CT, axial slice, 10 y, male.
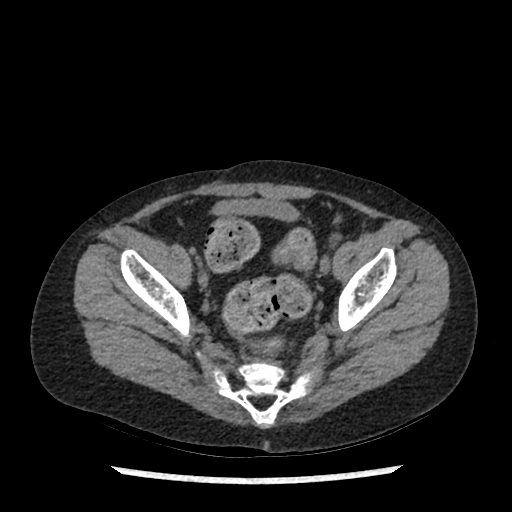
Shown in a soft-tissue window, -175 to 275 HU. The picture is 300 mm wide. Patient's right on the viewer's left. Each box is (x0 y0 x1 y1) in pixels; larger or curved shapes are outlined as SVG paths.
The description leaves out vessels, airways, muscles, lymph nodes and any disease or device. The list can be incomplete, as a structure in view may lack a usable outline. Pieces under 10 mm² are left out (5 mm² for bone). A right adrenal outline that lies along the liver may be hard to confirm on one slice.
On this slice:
Large intestine: outline M221 217L237 218L249 222L256 229L260 244L257 251L239 269L217 273L212 271L206 262L203 243L207 228L213 221Z; outline M295 227L309 230L316 245V260L306 279L312 293L310 309L298 318L280 317L268 330L234 337L222 320V304L226 294L246 280L287 272L286 268L272 263L269 253Z
Urinary bladder: (210 198 300 222)
Rectum: (245 334 285 355)
Bones: outline M128 249L133 250L161 274L183 298L189 319L186 335L181 333L146 303L128 285L121 270L122 254Z; outline M249 364H266L283 371V376L274 387L275 391L280 390L289 393L295 380L302 374L308 375V380L310 381L309 388L303 395L282 405L271 423H258L251 413L240 403L219 392L220 386L216 381L214 373L217 369L223 372L229 389L232 392L244 389L251 392L245 398L256 410L264 412L273 405L277 399V394L256 393L248 385L240 369L244 365Z; outline M382 248H388L393 251L396 267L394 280L381 299L355 325L343 330L338 321L339 297L355 273L372 260Z
Skin surface: outline M257 160L312 164L371 180L423 208L445 227L464 255L477 301L473 350L461 379L451 392L407 425L364 443L286 455L179 443L71 407L55 398L41 383L34 368L30 330L40 287L65 241L99 210L142 186L172 176Z